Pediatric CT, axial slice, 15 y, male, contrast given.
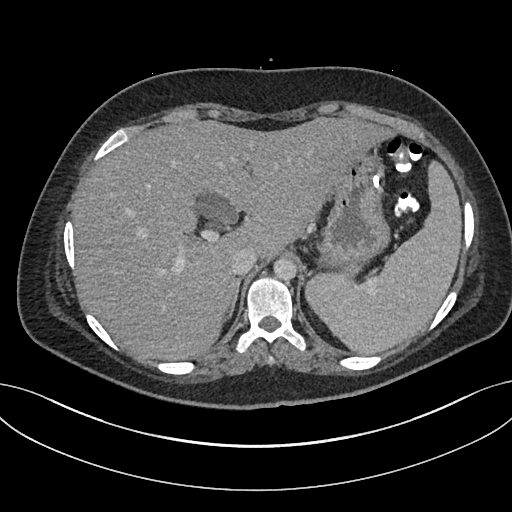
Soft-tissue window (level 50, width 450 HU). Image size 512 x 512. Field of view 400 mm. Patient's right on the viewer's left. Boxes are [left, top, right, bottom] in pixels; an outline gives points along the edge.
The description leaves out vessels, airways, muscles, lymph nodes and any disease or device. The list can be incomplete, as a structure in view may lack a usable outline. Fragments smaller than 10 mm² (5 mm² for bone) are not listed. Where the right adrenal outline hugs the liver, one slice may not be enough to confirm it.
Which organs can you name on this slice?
Liver, gallbladder, right adrenal gland, spinal canal, spleen, stomach and large intestine.
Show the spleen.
Outline 434,160 448,174 460,211 460,243 450,283 437,309 411,337 381,351 356,351 345,344 313,309 306,297 306,285 320,272 339,274 354,285 376,278 392,254 426,224 431,212 428,168.
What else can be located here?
- Liver: outline 320,117 362,120 391,128 395,133 368,148 342,172 322,207 297,238 260,259 237,278 217,336 207,349 182,359 165,359 122,345 92,311 78,272 74,217 80,194 91,172 120,146 146,132 171,124 215,121 253,131 279,131 with a hole 200,191 215,191 229,198 240,212 239,221 234,226 223,226 198,216 191,204
- Gallbladder: outline 208,192 223,196 235,207 238,213 238,218 235,223 220,223 200,215 195,210 194,201 196,197 199,194
- Right adrenal gland: outline 240,279 241,280 238,286 237,295 231,313 231,317 227,318 227,311 233,298 236,284 237,281
- Spinal canal: outline 268,316 274,317 278,323 276,328 270,332 260,327 261,320 264,317
- Stomach: outline 366,155 377,157 383,166 380,207 389,227 389,239 379,253 349,268 323,260 321,243 339,180 350,166
- Large intestine: outline 395,136 401,137 408,143 412,141 416,142 423,148 421,157 417,161 411,160 411,168 407,171 399,171 396,169 393,160 387,155 385,151 385,145 387,141; outline 400,188 405,188 414,195 419,204 419,208 413,213 408,211 398,217 394,213 394,208 396,205 396,195
- Bones: outline 68,222 72,226 73,233 72,236 74,253 72,267 68,261 64,247 64,230; outline 88,315 92,316 99,323 116,348 112,347 104,341 92,329 86,317; outline 119,130 122,130 125,133 127,137 126,140 96,159 96,155 104,143; outline 173,362 189,362 192,364 193,367 190,371 181,374 167,373 162,371 158,367 159,364; outline 266,278 276,280 286,287 291,299 291,327 303,339 304,349 300,349 283,336 278,336 270,342 258,336 242,352 237,349 240,337 251,326 248,317 249,290 254,282 with a hole 269,313 281,322 281,325 273,332 267,332 257,325 262,317; outline 350,357 378,357 379,360 376,364 365,369 351,369 342,365 341,363 342,360; outline 452,292 455,293 455,301 453,305 448,312 433,327 430,327 442,304; outline 467,203 471,207 471,211 473,214 473,234 471,237 471,241 467,246 465,239 464,213 464,209
- Skin surface: outline 315,66 364,68 396,76 436,99 467,133 487,166 510,217 511,313 498,331 435,365 370,393 251,410 195,407 144,395 57,357 30,337 20,319 16,297 24,237 36,203 58,159 76,131 98,107 123,89 166,72 194,68 308,69